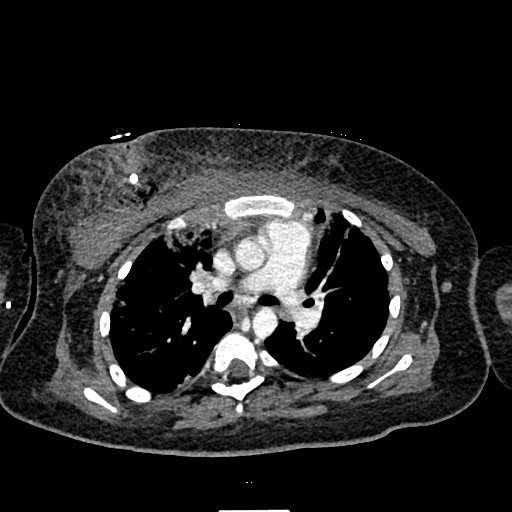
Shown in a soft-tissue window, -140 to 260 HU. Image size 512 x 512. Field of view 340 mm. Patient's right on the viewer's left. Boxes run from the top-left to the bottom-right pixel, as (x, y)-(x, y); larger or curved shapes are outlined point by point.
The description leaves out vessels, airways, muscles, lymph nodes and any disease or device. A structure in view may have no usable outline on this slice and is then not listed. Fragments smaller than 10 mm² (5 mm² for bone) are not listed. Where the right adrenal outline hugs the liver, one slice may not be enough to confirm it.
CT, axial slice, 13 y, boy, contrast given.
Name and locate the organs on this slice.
Spinal canal at (230, 362)-(247, 377). Right lung at outline (158, 240) (173, 253) (201, 251) (210, 257) (209, 267) (206, 268) (198, 259) (187, 276) (190, 292) (199, 297) (206, 308) (214, 306) (220, 295) (231, 295) (221, 307) (229, 315) (231, 327) (215, 342) (199, 370) (194, 375) (185, 375) (166, 392) (152, 391) (134, 382) (116, 358) (110, 339) (112, 311) (126, 304) (116, 295) (118, 290) (125, 284) (136, 259) (149, 244) with a hole (188, 315) (192, 325) (182, 336) (181, 326); 52.0 cm². Left lung: outline (336, 215) (366, 236) (379, 256) (387, 274) (387, 319) (380, 335) (362, 358) (328, 375) (302, 375) (276, 360) (266, 349) (265, 341) (281, 322) (292, 323) (299, 340) (318, 326) (327, 293) (321, 284) (308, 292) (306, 283) (317, 267) (320, 242); 47.3 cm². Thymus: (229, 217)-(264, 238); 2.2 cm². The esophagus is at (230, 305)-(246, 326); 1.2 cm². The bones are at outline (85, 388) (90, 388) (93, 390) (116, 410) (113, 412) (101, 404) (88, 399) (84, 394); (99, 312)-(109, 335); (110, 364)-(125, 386); (118, 261)-(131, 278); (126, 387)-(149, 402); (169, 218)-(184, 227); outline (256, 376) (261, 376) (263, 380) (248, 391) (240, 400) (232, 395) (221, 394) (212, 388) (212, 386) (217, 383) (223, 384) (226, 387) (240, 385) (247, 383); (215, 334)-(257, 371); (225, 195)-(293, 218); (260, 351)-(276, 365); outline (355, 365) (361, 366) (362, 369) (356, 376) (350, 380) (345, 382) (337, 382) (332, 380) (331, 378) (335, 374); (343, 210)-(360, 225); outline (406, 354) (409, 354) (412, 360) (405, 369) (397, 370) (387, 375) (372, 387) (368, 386) (372, 382) (392, 370) (401, 358); (372, 335)-(388, 357); (382, 254)-(392, 269); (389, 296)-(400, 317). Skin surface at outline (187, 127) (286, 130) (335, 136) (386, 152) (431, 180) (464, 215) (481, 247) (510, 244) (510, 388) (491, 379) (466, 408) (447, 419) (429, 425) (404, 427) (362, 443) (221, 458) (159, 455) (104, 447) (31, 425) (1, 409) (1, 222) (26, 229) (50, 181) (82, 152) (121, 134) (137, 136) (156, 130).